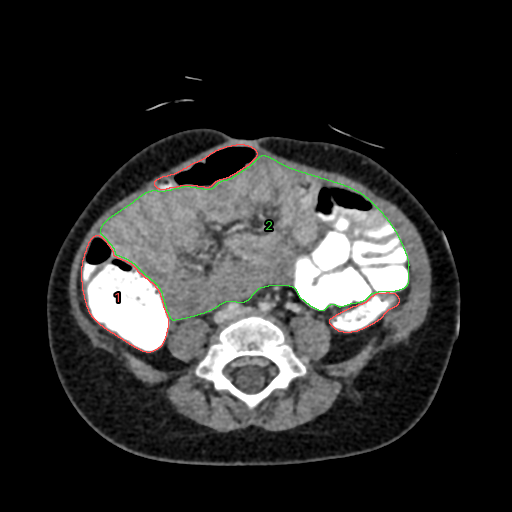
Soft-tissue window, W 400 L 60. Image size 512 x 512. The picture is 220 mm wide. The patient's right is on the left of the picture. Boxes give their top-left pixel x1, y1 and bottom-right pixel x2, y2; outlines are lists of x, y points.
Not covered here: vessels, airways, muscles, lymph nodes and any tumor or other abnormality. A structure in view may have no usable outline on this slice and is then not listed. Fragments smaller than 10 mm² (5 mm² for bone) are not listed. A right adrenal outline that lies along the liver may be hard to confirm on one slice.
Axial CT, male aged 3, contrast given.
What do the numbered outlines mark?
1: large bowel
2: small bowel
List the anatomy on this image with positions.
Small bowel: outline [261, 155, 290, 168, 343, 184, 367, 197, 387, 218, 403, 245, 409, 264, 407, 285, 395, 291, 372, 293, 360, 302, 340, 307, 331, 304, 324, 310, 310, 306, 291, 286, 269, 285, 259, 288, 244, 302, 226, 301, 204, 313, 172, 320, 158, 286, 133, 263, 115, 254, 100, 233, 102, 224, 145, 192, 183, 186, 210, 189, 245, 169]; area 60.0 cm²
Large bowel: outline [95, 235, 101, 236, 115, 256, 131, 263, 158, 289, 168, 317, 168, 328, 162, 345, 157, 349, 146, 352, 134, 347, 100, 325, 89, 313, 82, 290, 81, 266, 88, 242]; outline [236, 144, 251, 146, 256, 150, 257, 155, 248, 165, 229, 177, 220, 179, 209, 187, 181, 185, 159, 189, 154, 185, 156, 179, 173, 174, 204, 158, 215, 150]; outline [386, 292, 395, 293, 399, 298, 399, 302, 374, 323, 357, 331, 351, 332, 338, 331, 329, 323, 329, 319, 336, 314, 352, 306, 365, 302, 376, 293]; area 18.9 cm²
Bone: outline [249, 317, 260, 317, 277, 327, 283, 335, 283, 343, 290, 348, 305, 368, 304, 373, 291, 378, 285, 387, 274, 388, 251, 407, 228, 389, 216, 388, 211, 379, 196, 372, 211, 348, 221, 343, 220, 334, 230, 325] with a hole [239, 355, 264, 355, 277, 364, 280, 373, 258, 394, 242, 393, 221, 373, 223, 366]
Body surface (skin): outline [193, 129, 211, 130, 237, 142, 286, 137, 332, 142, 353, 148, 392, 173, 441, 229, 451, 249, 459, 280, 459, 330, 431, 403, 419, 420, 394, 441, 356, 455, 287, 465, 172, 463, 136, 455, 111, 443, 82, 418, 69, 400, 52, 360, 46, 319, 47, 289, 56, 256, 83, 209, 115, 171, 152, 143]